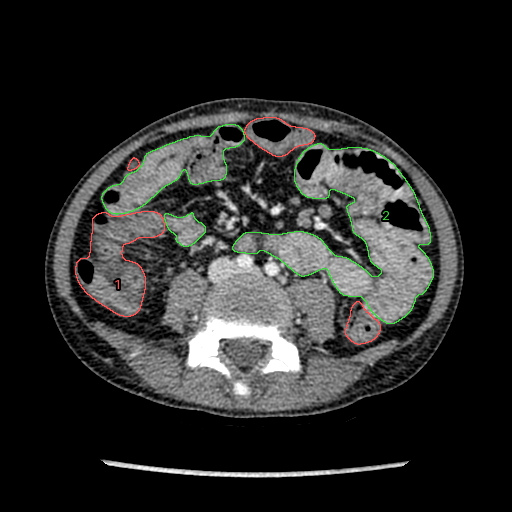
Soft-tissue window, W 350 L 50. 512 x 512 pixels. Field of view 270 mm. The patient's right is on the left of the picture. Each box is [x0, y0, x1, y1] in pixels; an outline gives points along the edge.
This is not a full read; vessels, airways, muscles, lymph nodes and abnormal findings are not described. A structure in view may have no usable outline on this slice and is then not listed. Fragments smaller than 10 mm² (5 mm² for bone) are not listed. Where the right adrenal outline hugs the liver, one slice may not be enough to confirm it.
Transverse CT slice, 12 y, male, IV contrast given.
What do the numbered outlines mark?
1: large intestine
2: small intestine
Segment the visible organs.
- Small intestine: outline 225,124 238,125 243,131 244,140 223,151 226,164 223,179 192,184 184,169 176,180 132,211 116,214 105,208 102,193 135,171 142,164 146,153 189,136 209,136 218,126; [164, 212, 205, 246]; outline 317,143 329,149 361,147 379,153 395,165 415,194 430,232 430,242 418,246 431,263 433,277 426,290 415,298 411,310 394,323 378,318 360,296 340,293 325,268 301,276 263,250 245,253 232,249 245,232 281,234 303,231 317,236 335,255 350,259 372,276 381,272 370,261 365,242 352,230 346,206 354,199 334,189 326,198 307,197 296,186 294,169 298,158 304,150
- Large intestine: outline 141,211 159,213 163,218 164,230 157,236 139,237 122,247 122,256 137,263 145,276 139,310 133,315 123,316 84,291 77,280 75,266 80,258 89,255 92,218 96,214 106,212 120,216; [127, 157, 139, 170]; [244, 117, 315, 156]; [345, 301, 380, 344]
- Bones: outline 212,318 226,323 275,326 278,335 296,348 298,369 264,372 264,368 273,358 271,354 273,343 269,339 252,335 222,337 218,340 218,353 215,357 227,369 228,375 212,367 199,364 190,365 188,363 189,343 198,333 206,329 207,322; [236, 383, 246, 393]
- Skin surface: outline 225,98 309,102 354,116 397,143 426,171 445,196 461,238 464,264 461,292 441,343 422,368 401,385 320,415 226,418 168,407 124,391 91,371 65,342 48,303 45,258 52,227 69,193 96,161 144,126 183,108